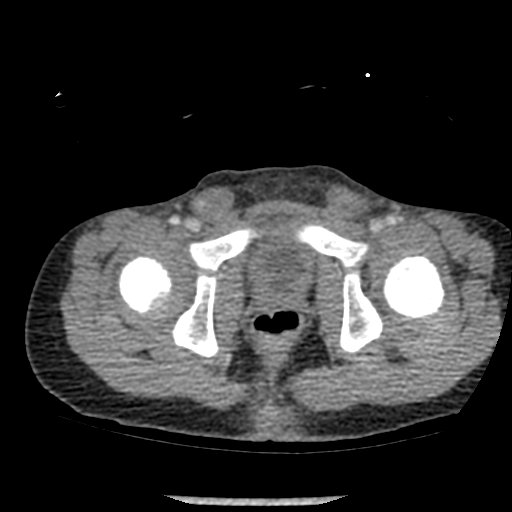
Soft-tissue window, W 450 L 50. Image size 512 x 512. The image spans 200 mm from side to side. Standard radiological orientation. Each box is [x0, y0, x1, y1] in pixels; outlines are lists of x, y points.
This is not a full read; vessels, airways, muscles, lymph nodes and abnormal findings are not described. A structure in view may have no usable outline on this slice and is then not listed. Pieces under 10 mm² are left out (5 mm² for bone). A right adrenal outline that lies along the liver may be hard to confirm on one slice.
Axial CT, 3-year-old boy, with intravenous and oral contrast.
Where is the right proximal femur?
Outline 139,256 153,258 162,264 169,275 171,284 169,295 160,306 141,312 134,310 124,301 118,288 118,277 122,268 129,261.
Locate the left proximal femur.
Outline 407,256 423,256 429,260 437,271 443,289 443,299 438,308 421,317 407,317 393,310 386,302 383,293 383,285 388,271 394,264.
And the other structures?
Urinary bladder: outline 282,235 291,236 302,242 313,258 314,269 309,281 303,289 294,293 259,289 251,282 247,272 247,259 252,248 266,238
Rectum: outline 269,306 295,308 306,318 303,335 273,384 268,382 262,359 252,347 246,330 248,316 258,309
Other bones: outline 201,275 215,278 212,327 218,349 213,355 208,357 176,344 172,333 180,316 194,303 197,293 197,280; outline 237,230 249,230 250,232 250,237 248,238 247,243 239,253 230,258 224,259 215,270 200,267 197,264 190,252 190,246 192,244 214,240; outline 307,226 321,226 347,240 364,244 366,249 353,265 346,266 338,257 322,253 299,238 299,233; outline 351,273 357,274 361,292 375,309 382,323 379,336 354,352 346,351 340,345 344,313 344,279 346,275
Skin surface: outline 295,165 332,168 402,202 476,213 510,227 511,271 507,299 510,308 477,383 457,409 428,422 357,440 316,444 245,443 141,429 88,417 65,405 41,384 26,351 26,313 38,272 50,250 64,234 99,214 175,196 215,172